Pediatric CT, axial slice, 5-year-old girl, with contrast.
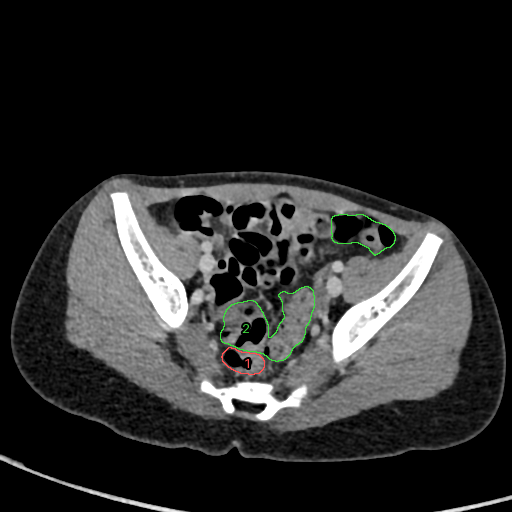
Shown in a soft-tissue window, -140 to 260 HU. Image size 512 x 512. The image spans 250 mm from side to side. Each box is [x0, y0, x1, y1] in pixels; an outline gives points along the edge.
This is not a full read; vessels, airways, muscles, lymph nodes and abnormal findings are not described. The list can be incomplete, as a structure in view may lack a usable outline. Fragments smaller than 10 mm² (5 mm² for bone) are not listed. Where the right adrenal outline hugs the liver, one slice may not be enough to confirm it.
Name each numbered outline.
1: rectum
2: large bowel
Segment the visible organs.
[{"structure": "small bowel", "location": ["outline 194,193 212,196 229,205 286,198 326,214 329,235 317,238 311,257 296,264 293,283 248,288 240,299 217,312 209,287 209,275 216,269 216,262 224,251 210,240 181,231 173,216 176,200"]},
{"structure": "large bowel", "location": ["outline 304,286 313,290 314,307 302,341 285,359 271,360 262,353 239,349 221,341 223,316 231,304 247,300 255,301 267,321 270,337 284,317 278,294 282,291 292,293", "[331, 214, 395, 255]"]},
{"structure": "rectum", "location": ["[221, 347, 264, 374]"]},
{"structure": "bone", "location": ["outline 118,192 126,194 137,223 155,256 184,288 187,312 182,322 176,327 168,325 161,318 122,247 112,200 112,195", "outline 204,382 208,382 217,389 232,388 245,382 267,384 270,386 270,395 278,402 286,400 299,388 304,388 305,391 296,405 282,407 269,418 261,419 258,415 266,407 263,402 234,398 231,401 233,409 229,412 224,408 221,401 217,397 202,389 202,384", "outline 428,234 435,235 441,242 419,287 362,346 343,359 336,360 332,336 340,319 353,306 381,291 405,267"]},
{"structure": "body surface (skin)", "location": ["outline 247,170 299,174 344,184 428,214 454,233 487,282 508,352 508,373 499,406 478,434 444,449 338,463 288,463 233,454 210,455 128,439 55,407 29,386 12,354 12,315 24,278 40,246 75,201 100,182 120,174 173,175"]}]